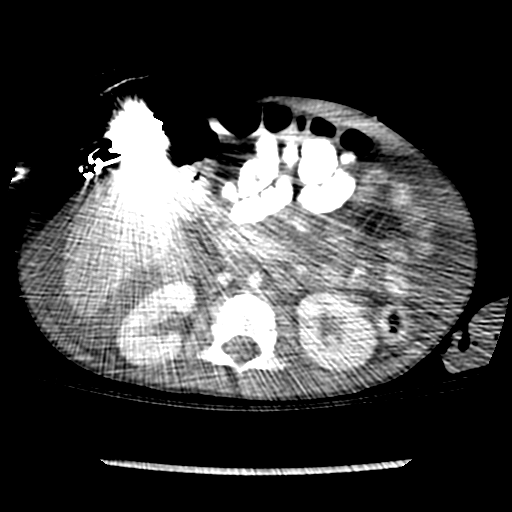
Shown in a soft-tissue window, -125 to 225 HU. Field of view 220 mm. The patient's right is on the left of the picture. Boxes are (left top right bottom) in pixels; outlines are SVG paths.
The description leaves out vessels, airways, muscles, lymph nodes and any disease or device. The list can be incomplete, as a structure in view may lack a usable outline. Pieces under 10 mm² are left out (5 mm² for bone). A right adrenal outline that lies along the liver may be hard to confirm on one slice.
CT, axial slice, 2-year-old male, IV and oral contrast given.
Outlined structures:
- Liver: outline M112 173L121 174L148 190L163 194L173 227V247L161 265L129 279L93 311L82 315L70 303L64 286L66 239L83 200Z; 19.4 cm²
- Duodenum: (212 231 280 263); 2.8 cm²
- Small intestine: outline M260 134L327 138L334 142L337 150L352 152L360 164L386 168L412 186L415 195L430 207L436 231L434 254L413 266L416 287L411 295L399 297L359 288L331 287L321 285L311 277L319 262L339 267L366 263L379 270L382 267L380 243L407 230L401 216L389 203L353 206L348 200L335 211L315 213L291 202L260 223H236L228 219L232 204L221 199V187L227 180L234 181L241 164L255 154L254 140Z; 29.8 cm²
- Large intestine: outline M212 96L287 104L303 112L327 116L338 127H357L375 142L367 154L360 155L349 148L340 149L331 138L314 133L264 132L240 138L222 132L221 146L214 162L213 184L201 210L188 218L176 217L166 205V195L176 182L165 158L166 131L158 110L168 104Z; (374 302 413 347); 20.9 cm²
- Right kidney: outline M173 280H184L192 284L195 289L193 305L185 315L176 313L164 315L154 332L162 335L177 328L182 336L179 351L168 361L157 365L144 366L128 361L119 351L116 342L120 324L128 312L145 296L162 284Z; 7.8 cm²
- Left kidney: outline M320 291L345 296L360 306L371 320L378 342L373 355L364 364L335 371L317 364L303 351L298 338L295 308L303 297Z; 9.5 cm²
- Bones: outline M245 293H250L264 301L274 313V329L277 333L272 352L278 362L284 364L281 368L278 366L270 369L248 368L239 372L231 365H220L198 357L214 341L211 327L216 321L218 308L227 298Z with a hole M238 334L250 336L261 350L259 356L240 366H236L219 347L222 342Z
- Skin surface: outline M212 95L238 101L252 96L300 97L347 106L378 120L402 136L455 185L465 201L475 230V282L458 318L447 326L429 353L405 373L355 393H317L308 399L260 400L174 393L117 381L89 371L66 358L42 334L26 306L18 281V246L29 214L44 201L68 194L88 170L101 166L143 140L163 122L157 111L162 105Z